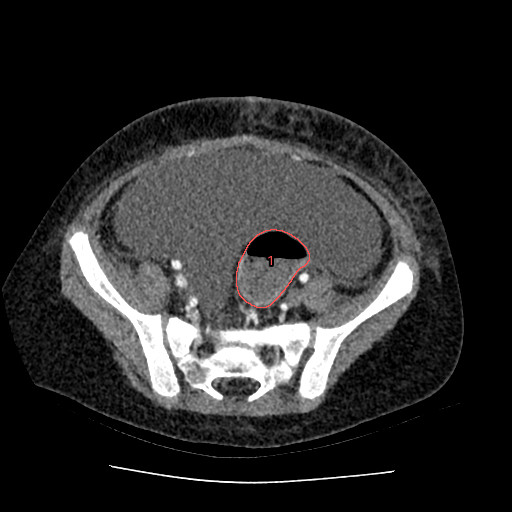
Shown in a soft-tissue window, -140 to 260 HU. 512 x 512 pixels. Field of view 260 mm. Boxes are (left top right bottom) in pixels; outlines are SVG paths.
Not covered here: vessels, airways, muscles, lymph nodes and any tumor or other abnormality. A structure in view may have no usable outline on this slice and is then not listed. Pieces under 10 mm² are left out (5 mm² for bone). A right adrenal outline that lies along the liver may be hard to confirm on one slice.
Transverse CT slice, boy aged 4, with intravenous contrast.
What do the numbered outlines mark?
1: large intestine
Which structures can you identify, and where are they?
[{"structure": "large intestine", "location": ["outline M270 229L282 230L297 238L306 247L309 260L296 272L270 305L256 307L239 295L236 271L249 242L257 234Z"]},
{"structure": "bones", "location": ["outline M76 232L87 235L98 265L127 304L140 313L160 316L163 345L179 389L175 395H162L154 389L147 360L133 324L95 291L87 281L69 242Z", "outline M170 318H177L197 329L198 336L189 344L188 353L199 360L208 359L216 353L215 332L261 331L273 326L303 323L309 327L310 337L297 363L289 367L291 374L287 379L277 378L271 389L250 401L249 397L261 385L256 379L241 375L219 376L210 383L221 395L218 399L186 381L178 364L180 358L173 354L167 338L166 327Z with a hole M267 343L280 345L286 359L278 365H265L259 358V352Z", "outline M399 262L405 263L412 272L410 291L360 322L341 341L327 374L323 391L313 398L304 397L300 393L301 378L305 365L314 352L316 328L339 327L359 315L379 295Z"]},
{"structure": "skin surface", "location": ["outline M215 96L288 100L339 114L387 144L420 179L437 208L445 230L463 313V336L456 365L445 383L432 395L414 405L322 439L269 449H240L189 443L137 429L53 393L32 377L14 338L1 298V285L55 197L80 164L126 124L168 104Z"]}]